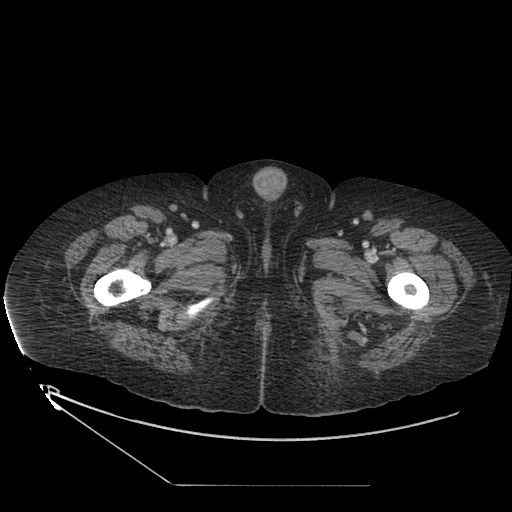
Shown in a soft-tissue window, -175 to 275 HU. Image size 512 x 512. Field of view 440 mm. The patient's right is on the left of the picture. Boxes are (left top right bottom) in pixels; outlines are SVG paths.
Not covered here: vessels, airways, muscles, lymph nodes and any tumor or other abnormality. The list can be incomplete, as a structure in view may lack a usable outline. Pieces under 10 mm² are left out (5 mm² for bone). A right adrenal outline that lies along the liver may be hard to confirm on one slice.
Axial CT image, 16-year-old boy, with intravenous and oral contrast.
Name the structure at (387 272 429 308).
Left proximal femur.
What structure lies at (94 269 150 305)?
Right proximal femur.
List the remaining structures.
Other bones: outline M206 299H210V301L203 308L192 317L188 315L187 311L190 306Z
Outer skin contour: outline M253 160L288 162L317 174L330 184L351 178H373L401 184L446 198L480 220L511 254L509 296L497 339L485 365L466 377L443 383L424 393L350 413L308 417L282 415L264 409L249 413H223L174 407L137 395L95 375L42 365L21 351L4 306V284L18 251L54 211L85 192L123 178L181 172L205 180L230 166Z